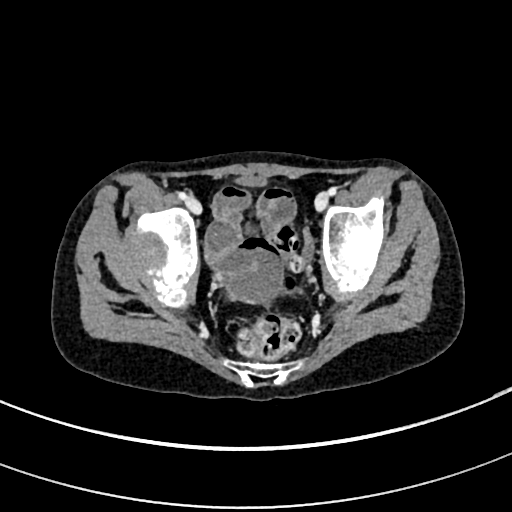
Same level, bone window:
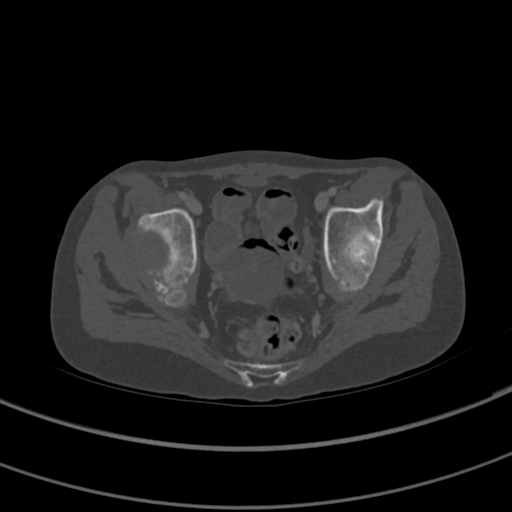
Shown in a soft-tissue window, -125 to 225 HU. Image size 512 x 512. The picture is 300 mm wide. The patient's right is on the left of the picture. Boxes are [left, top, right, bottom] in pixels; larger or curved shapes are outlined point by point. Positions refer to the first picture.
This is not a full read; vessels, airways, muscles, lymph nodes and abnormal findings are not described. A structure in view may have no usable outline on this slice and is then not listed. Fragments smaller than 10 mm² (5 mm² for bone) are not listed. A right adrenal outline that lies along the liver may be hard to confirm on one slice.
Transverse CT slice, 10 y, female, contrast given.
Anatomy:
Small intestine: outline 229,184 249,191 254,205 259,194 268,187 289,189 295,197 295,217 278,225 265,237 281,253 284,265 283,294 275,298 268,309 261,304 232,300 203,258 204,232 213,219 212,198 216,191; [301, 226, 314, 263]
Rectum: [236, 311, 301, 361]
Large intestine: outline 286,223 291,224 296,232 299,241 297,252 301,256 304,263 303,269 294,274 297,280 295,288 289,292 286,292 283,289 285,276 284,256 282,252 267,239 270,233
Skeleton: outline 171,208 180,208 191,218 197,249 195,268 182,286 185,297 179,305 168,305 160,300 160,294 154,284 156,280 162,278 158,272 167,263 168,246 156,232 145,231 138,225 142,215; [239, 370, 251, 386]; outline 252,364 278,365 282,370 286,371 287,374 282,381 277,383 275,381 278,370 276,367 258,369 253,368 249,365; outline 373,198 383,202 381,216 383,236 375,265 361,288 342,291 328,270 324,258 324,221 329,209 334,206 357,208 364,206
Outer skin contour: outline 244,150 292,152 335,161 385,158 414,172 441,201 459,249 465,310 453,342 430,361 387,379 278,401 202,399 155,393 105,381 71,365 54,340 50,302 56,255 76,205 105,176 127,164 144,160 168,163